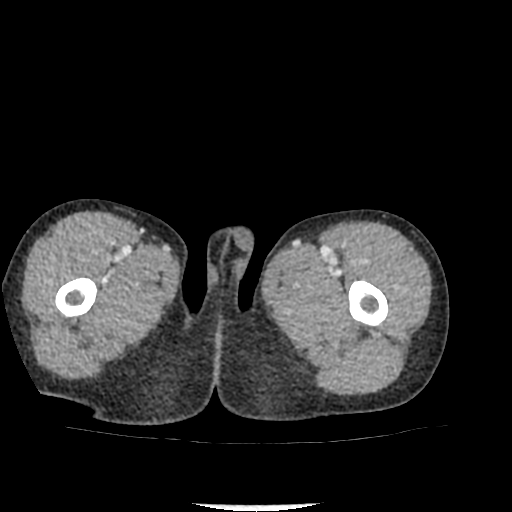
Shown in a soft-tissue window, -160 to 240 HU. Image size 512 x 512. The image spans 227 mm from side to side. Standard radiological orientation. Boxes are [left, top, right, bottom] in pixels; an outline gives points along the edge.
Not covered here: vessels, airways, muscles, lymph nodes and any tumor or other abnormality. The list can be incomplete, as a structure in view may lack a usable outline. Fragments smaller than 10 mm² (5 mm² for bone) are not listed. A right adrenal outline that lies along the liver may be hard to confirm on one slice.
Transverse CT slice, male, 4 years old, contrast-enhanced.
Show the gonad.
At [233, 227, 252, 250].
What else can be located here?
- Bone: [55, 277, 96, 316]; [348, 280, 388, 325]
- Body surface (skin): outline 84,199 124,204 151,214 172,228 189,252 186,287 192,295 197,295 203,286 206,245 227,224 245,223 250,226 257,246 264,249 297,223 321,214 367,209 398,216 423,234 435,251 444,273 448,325 439,362 429,380 413,397 394,407 373,412 299,421 266,421 243,417 213,405 187,419 164,425 134,426 103,421 72,402 46,393 37,385 23,360 1,302 1,275 30,226 52,208